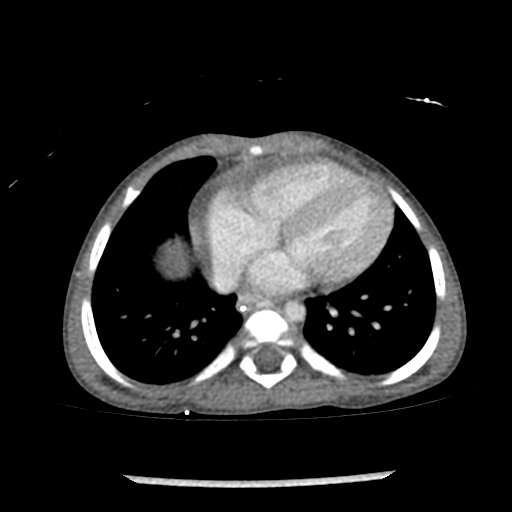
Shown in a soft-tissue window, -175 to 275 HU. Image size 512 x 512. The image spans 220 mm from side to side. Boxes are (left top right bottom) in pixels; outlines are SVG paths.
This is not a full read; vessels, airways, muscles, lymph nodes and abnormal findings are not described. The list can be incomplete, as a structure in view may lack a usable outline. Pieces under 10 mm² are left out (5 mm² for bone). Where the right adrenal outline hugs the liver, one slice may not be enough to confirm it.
CT, axial slice, male aged 2, IV and oral contrast given.
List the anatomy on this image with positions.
Right lung: outline M198 156H210L216 165L187 208L188 237L176 233L163 241L153 254V265L169 281L185 280L197 271L217 294L234 295V307L242 321L221 350L193 375L170 383H145L123 373L110 360L100 342L92 311L94 276L112 231L149 180L173 162Z. Liver: (157 240 191 278). The heart is at outline M304 160L349 168L364 176L387 197L393 210L392 225L376 257L344 284L330 290L302 294H263L215 279L203 253L204 215L211 196L271 169Z. Esophagus at (236 298 251 314). Spinal canal at (255 346 280 369). The left lung is at outline M397 208L414 228L429 258L435 291L431 330L421 348L402 365L384 373L349 371L327 359L304 336L305 301L339 290L374 263L394 227Z. Skeleton at outline M84 301L88 302L89 304L94 329L98 342L104 354L117 374L127 385L108 374L99 365L92 355L86 342L82 326L81 314Z; (90 225 109 270); (124 187 138 205); outline M230 347L233 350V357L225 366L208 377L199 380L196 379Z; outline M288 354L291 355L295 361L294 367L287 375L270 387H266L250 377L240 366L243 359L245 357H248L251 359L255 366L256 374H278L282 371V362Z; (245 310 291 345); (250 146 261 153); (302 346 340 376); outline M436 328L439 331L437 343L430 356L423 364L414 372L403 379L392 383H384L395 371L409 362L422 349L432 332Z; outline M391 190L398 194L408 205L417 219L419 227H417L409 219L394 199Z; (430 248 444 296). The outer skin contour is at outline M292 130L329 136L374 158L401 181L423 209L449 255L465 308V341L453 370L430 389L361 409L327 405L320 409L255 415H207L189 410L155 413L122 409L91 395L76 380L68 365L62 322L74 265L94 221L112 193L143 164L189 138L204 134L256 137Z.